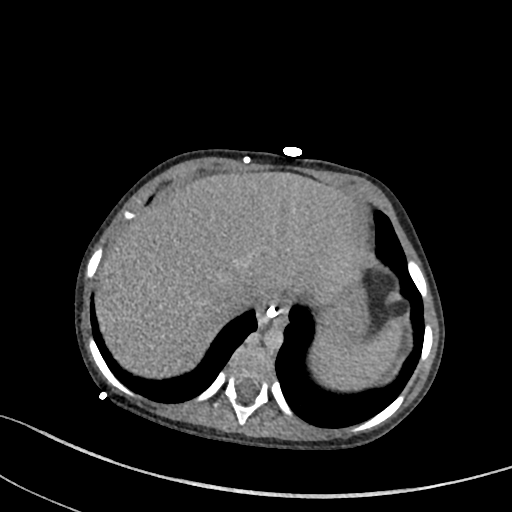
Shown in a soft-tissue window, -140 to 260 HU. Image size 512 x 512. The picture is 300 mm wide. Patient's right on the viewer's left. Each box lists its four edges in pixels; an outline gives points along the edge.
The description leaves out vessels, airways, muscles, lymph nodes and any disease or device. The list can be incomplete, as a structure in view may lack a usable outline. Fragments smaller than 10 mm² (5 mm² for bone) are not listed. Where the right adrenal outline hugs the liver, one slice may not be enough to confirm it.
Axial CT, 3-year-old boy, with contrast.
Structures:
Right lung: outline (247, 312) (253, 313) (256, 327) (232, 351) (215, 378) (202, 391) (182, 401) (157, 401) (123, 383) (108, 366) (100, 352) (93, 330) (95, 323) (106, 350) (121, 370) (144, 384) (161, 386) (165, 381) (186, 376) (194, 371) (202, 363) (206, 353) (223, 329)
Liver: outline (244, 172) (292, 172) (332, 186) (353, 198) (363, 210) (368, 226) (368, 251) (361, 275) (319, 308) (298, 298) (273, 296) (259, 300) (226, 321) (198, 363) (184, 373) (162, 379) (132, 373) (109, 350) (96, 316) (94, 288) (108, 248) (120, 231) (156, 199) (205, 176)
Spinal canal: left=235, top=376, right=259, bottom=401
Esophagus: left=256, top=299, right=288, bottom=329
Left lung: outline (377, 213) (385, 215) (389, 221) (403, 251) (407, 273) (421, 297) (423, 339) (419, 356) (401, 390) (380, 411) (341, 427) (315, 425) (289, 405) (276, 372) (276, 359) (284, 344) (286, 327) (292, 322) (290, 313) (294, 307) (307, 313) (313, 328) (301, 360) (307, 388) (312, 396) (329, 408) (333, 408) (337, 400) (347, 403) (361, 394) (391, 386) (400, 377) (404, 363) (414, 351) (416, 330) (411, 317) (412, 304) (402, 294) (398, 274) (376, 252)
Spleen: outline (396, 317) (401, 318) (403, 323) (399, 352) (379, 381) (356, 391) (335, 390) (318, 382) (308, 367) (308, 355) (318, 326) (335, 338) (356, 341) (371, 336) (386, 322)
Stomach: left=318, top=282, right=369, bottom=339
Bones: left=88, top=251, right=101, bottom=275; outline (91, 343) (95, 345) (107, 368) (114, 378) (132, 394) (129, 394) (114, 385) (104, 375) (94, 359) (90, 348); left=126, top=213, right=131, bottom=217; left=201, top=374, right=223, bottom=399; outline (231, 380) (233, 382) (235, 390) (234, 401) (237, 405) (245, 408) (252, 406) (255, 403) (264, 385) (267, 387) (266, 401) (257, 406) (243, 422) (239, 421) (234, 406) (226, 394) (226, 389); left=271, top=383, right=289, bottom=412; outline (398, 398) (401, 398) (399, 406) (388, 417) (370, 427) (358, 430) (356, 429) (374, 418); outline (410, 263) (415, 264) (423, 276) (425, 281) (424, 294) (421, 293) (410, 274) (408, 267); left=422, top=328, right=431, bottom=358
Skin surface: outline (207, 149) (314, 158) (353, 168) (382, 183) (405, 211) (437, 289) (443, 316) (443, 348) (435, 376) (423, 397) (377, 439) (341, 449) (279, 449) (209, 439) (166, 427) (123, 409) (109, 401) (107, 393) (97, 387) (84, 362) (76, 332) (76, 280) (84, 253) (111, 210) (144, 175) (174, 156)